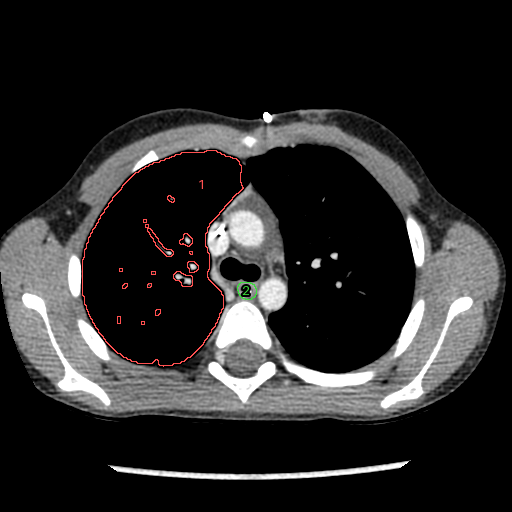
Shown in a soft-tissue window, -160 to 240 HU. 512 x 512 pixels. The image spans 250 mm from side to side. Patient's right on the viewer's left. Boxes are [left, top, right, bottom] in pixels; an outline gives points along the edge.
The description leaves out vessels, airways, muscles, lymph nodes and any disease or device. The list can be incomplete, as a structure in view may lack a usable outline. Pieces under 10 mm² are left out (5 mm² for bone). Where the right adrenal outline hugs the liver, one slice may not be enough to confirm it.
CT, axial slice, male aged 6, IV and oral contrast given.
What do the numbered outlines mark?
1: right lung
2: esophagus
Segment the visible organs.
[{"structure": "right lung", "location": ["outline 206,150 216,150 236,158 241,165 243,188 209,224 205,234 209,253 207,276 221,291 223,308 203,344 184,361 163,366 156,359 152,363 131,361 105,341 84,304 82,259 88,237 112,197 135,172 181,152 with a hole 148,228 164,248 173,252 170,256 155,244 with a hole 177,271 190,275 192,284 183,286 176,280 173,275"]},
{"structure": "vertebral canal", "location": ["[226, 340, 260, 376]"]},
{"structure": "esophagus", "location": ["[237, 282, 256, 299]"]},
{"structure": "left lung", "location": ["outline 298,146 332,148 354,160 377,183 399,213 413,259 411,300 399,332 381,354 346,371 323,371 303,363 282,344 270,325 270,316 286,304 290,295 284,236 280,218 266,198 251,180 245,184 242,182 242,168 251,158 263,156 271,150 with a hole 317,255 324,260 320,268 313,270 309,262 with a hole 349,269 354,271 337,290 333,283"]},
{"structure": "bone", "location": ["outline 25,293 34,294 44,301 48,324 62,355 75,371 103,390 109,399 108,405 106,405 97,396 90,392 82,389 63,390 58,385 58,383 64,378 65,368 55,348 52,345 50,336 47,332 48,329 46,323 41,314 33,308 28,308 22,301 22,296", "[68, 257, 80, 295]", "outline 80,321 83,321 89,325 102,340 107,354 106,359 103,359 95,354 83,338 78,325", "[134, 151, 157, 169]", "outline 211,362 217,363 229,376 239,379 252,378 257,374 258,369 266,362 271,362 275,367 274,373 256,387 249,394 244,402 231,388 228,387 210,372 208,368", "[216, 301, 270, 349]", "outline 284,362 323,374 343,375 369,372 371,375 366,381 359,384 343,386 321,386 315,383 307,382 297,374 289,371", "outline 466,296 471,298 472,304 466,310 456,314 449,322 439,349 421,379 420,385 423,392 416,398 398,400 385,408 383,407 381,403 387,396 405,387 421,371 440,338 450,306 458,298", "outline 419,301 423,302 424,308 418,328 408,346 400,354 396,355 395,353 399,343 402,329 414,306", "[407, 219, 424, 264]"]},
{"structure": "body surface (skin)", "location": ["outline 170,108 201,109 245,118 298,109 343,109 368,116 394,133 414,155 435,187 490,235 506,267 507,286 497,323 484,355 470,375 450,394 423,409 393,421 371,424 334,420 247,424 159,416 109,420 80,413 43,393 22,359 1,302 1,232 60,188 92,147 110,131 144,114"]}]